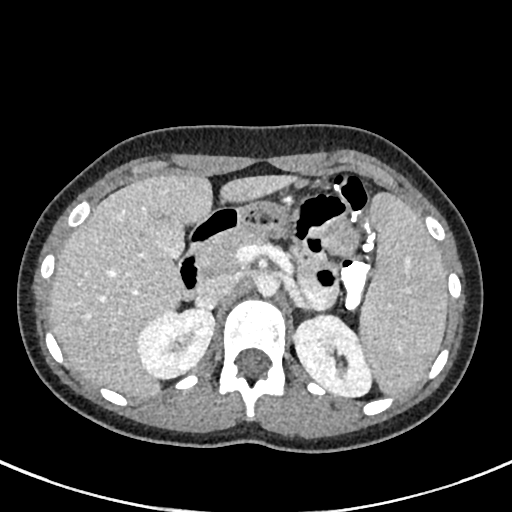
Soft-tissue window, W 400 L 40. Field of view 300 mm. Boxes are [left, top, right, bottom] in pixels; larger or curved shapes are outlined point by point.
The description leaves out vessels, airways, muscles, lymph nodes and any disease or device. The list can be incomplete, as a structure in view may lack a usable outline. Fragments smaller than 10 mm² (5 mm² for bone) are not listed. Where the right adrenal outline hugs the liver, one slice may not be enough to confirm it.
CT, axial slice, girl, 12 years old, contrast given.
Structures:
- Spinal canal: outline 251,348 262,351 267,356 269,361 267,369 257,377 247,377 243,375 236,364 237,356 243,350
- Liver: outline 174,174 207,179 211,205 204,215 190,222 162,208 154,208 146,216 145,230 151,243 174,264 173,283 179,303 157,312 136,335 134,351 137,363 160,387 152,399 141,399 110,387 87,383 70,370 49,324 49,297 60,250 101,201 132,183; outline 253,176 292,176 297,179 279,189 253,199 225,202 220,199 220,189 223,185 236,179
- Gallbladder: outline 155,209 164,210 174,214 184,224 184,249 176,261 173,261 164,255 156,247 148,234 146,221 150,212
- Spleen: outline 379,192 390,192 418,216 437,246 447,287 446,315 439,348 422,377 397,394 381,391 358,332 360,308 372,280 377,251 378,233 370,222 369,207 373,196
- Stomach: outline 259,201 273,202 284,210 289,220 285,236 281,238 265,237 257,235 245,227 237,226 216,235 203,246 195,247 188,244 187,237 190,231 213,210
- Pancreas: outline 239,228 248,231 254,236 267,239 268,243 241,244 235,250 235,256 245,265 242,269 204,276 202,267 203,255 208,244 215,238
- Duodenum: outline 189,247 202,248 202,255 200,261 201,280 195,297 190,301 184,301 181,298 175,283 176,267 178,262
- Small intestine: outline 315,192 333,192 337,195 347,207 349,220 361,234 361,242 356,250 338,261 337,299 332,307 324,311 313,311 306,303 296,280 289,251 294,204 301,196
- Large intestine: outline 345,172 358,175 369,190 367,216 376,235 369,280 361,304 354,313 349,313 344,308 339,269 341,261 355,253 361,246 362,231 354,224 347,204 336,192 332,189 313,190 310,187 317,179
- Right kidney: outline 190,308 203,308 213,317 214,328 205,352 190,369 179,376 163,379 150,375 138,360 136,352 138,335 159,313 169,309 183,312
- Left kidney: outline 321,315 339,319 357,337 372,380 364,394 346,397 326,390 311,377 298,358 294,343 297,328 305,321
- Skeleton: [41, 255, 54, 278]; [46, 333, 62, 362]; outline 83,202 85,202 89,206 88,214 81,223 75,226 70,225 68,219 71,212 79,204; [101, 388, 126, 405]; [176, 375, 197, 389]; outline 248,300 271,304 281,313 284,323 284,349 281,357 284,376 282,393 260,395 253,404 252,416 247,414 246,403 238,390 220,392 226,320 236,306 with a hole 246,347 262,349 273,364 267,373 268,377 257,381 252,388 243,378 235,376 237,368 233,363 239,351; [307, 383, 324, 395]; outline 388,398 391,399 391,402 382,411 370,415 364,412 364,406 366,404 373,401; [426, 217, 444, 239]; [429, 350, 447, 377]; [448, 274, 460, 297]
- Outer skin contour: outline 205,124 338,124 367,130 405,152 455,206 469,230 479,259 483,286 481,322 473,354 462,378 449,397 425,420 384,441 332,453 298,453 250,443 184,447 127,437 98,425 61,401 39,377 22,341 16,306 20,263 39,217 80,172 123,140 159,128